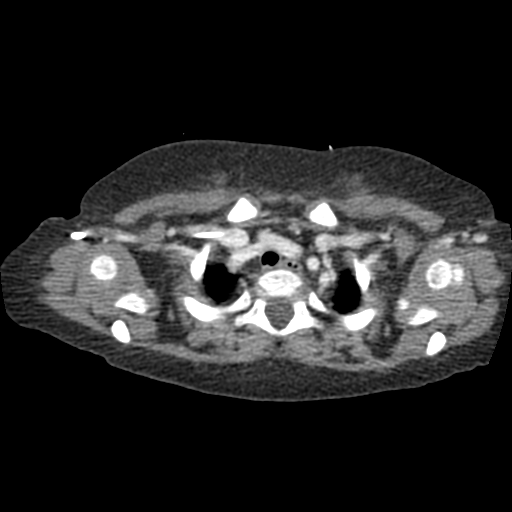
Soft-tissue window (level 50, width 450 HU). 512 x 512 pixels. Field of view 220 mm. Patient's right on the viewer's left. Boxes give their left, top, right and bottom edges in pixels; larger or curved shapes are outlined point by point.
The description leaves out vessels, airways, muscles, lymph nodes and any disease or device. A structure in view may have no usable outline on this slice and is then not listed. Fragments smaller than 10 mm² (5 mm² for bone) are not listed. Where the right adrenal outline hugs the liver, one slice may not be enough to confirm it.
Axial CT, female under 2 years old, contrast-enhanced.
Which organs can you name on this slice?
Right lung, esophagus, vertebral canal and left lung.
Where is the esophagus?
At left=261, top=259, right=302, bottom=272.
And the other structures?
- Right lung: outline (213, 263) (221, 264) (229, 273) (238, 276) (235, 289) (231, 296) (224, 301) (220, 302) (216, 302) (207, 295) (203, 285) (203, 278) (206, 268)
- Vertebral canal: outline (270, 300) (287, 300) (289, 302) (292, 308) (292, 317) (287, 323) (283, 325) (275, 325) (267, 318) (265, 313) (265, 307)
- Left lung: outline (344, 268) (348, 268) (351, 271) (359, 288) (361, 296) (360, 302) (355, 309) (347, 313) (340, 313) (333, 308) (331, 296) (339, 274)
- Bone: left=90, top=256, right=115, bottom=279; left=111, top=320, right=129, bottom=342; left=115, top=293, right=146, bottom=313; outline (243, 294) (246, 296) (249, 302) (248, 305) (233, 311) (224, 311) (220, 314) (221, 317) (211, 321) (202, 321) (198, 319) (191, 314) (184, 304) (184, 298) (191, 297) (210, 307) (224, 309) (231, 306); left=190, top=244, right=209, bottom=279; left=228, top=198, right=257, bottom=222; outline (298, 301) (301, 301) (305, 305) (309, 315) (315, 321) (315, 325) (303, 327) (283, 335) (270, 333) (261, 327) (251, 323) (246, 322) (236, 324) (236, 319) (247, 313) (253, 307) (263, 307) (264, 313) (269, 324) (275, 330) (280, 331) (287, 326) (294, 316) (293, 305) (295, 302); outline (278, 270) (284, 270) (288, 273) (295, 275) (298, 278) (300, 284) (295, 289) (296, 292) (290, 296) (262, 295) (260, 292) (260, 290) (264, 290) (260, 285) (262, 280) (268, 275); left=310, top=202, right=336, bottom=226; left=343, top=308, right=375, bottom=330; left=354, top=259, right=370, bottom=291; left=409, top=308, right=437, bottom=324; outline (439, 260) (448, 263) (451, 266) (450, 268) (452, 270) (456, 267) (460, 268) (463, 274) (461, 276) (461, 280) (457, 282) (452, 278) (450, 282) (444, 287) (431, 287) (426, 278) (426, 274) (430, 266); left=426, top=332, right=445, bottom=354
- Body surface (skin): outline (192, 139) (238, 140) (307, 148) (380, 146) (418, 156) (474, 185) (510, 224) (510, 304) (487, 358) (472, 369) (418, 387) (337, 399) (258, 401) (203, 393) (131, 373) (28, 328) (8, 313) (1, 302) (2, 257) (43, 222) (71, 212) (97, 181) (126, 161) (154, 147)